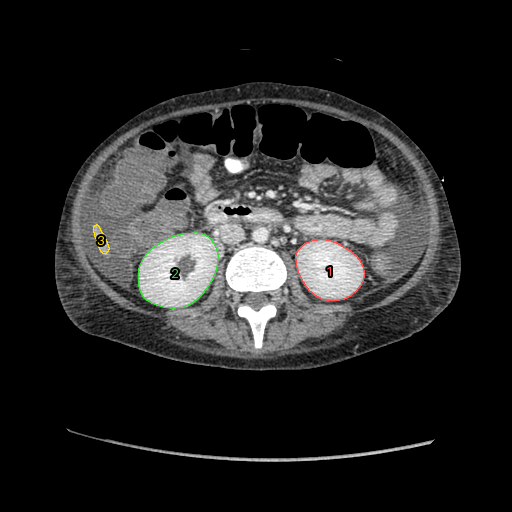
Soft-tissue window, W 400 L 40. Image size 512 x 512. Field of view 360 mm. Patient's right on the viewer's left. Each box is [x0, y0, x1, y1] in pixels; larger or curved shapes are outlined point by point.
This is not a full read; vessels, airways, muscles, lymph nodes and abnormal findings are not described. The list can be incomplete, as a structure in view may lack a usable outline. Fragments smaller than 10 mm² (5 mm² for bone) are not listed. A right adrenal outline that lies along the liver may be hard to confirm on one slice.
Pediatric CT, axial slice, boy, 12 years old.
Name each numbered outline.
1: left kidney
2: right kidney
3: liver
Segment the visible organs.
| Organ or tissue | Where |
|---|---|
| Liver | outline 96,224 99,226 107,241 109,249 106,253 102,253 100,251 96,242 93,232 93,226; area 1.4 cm² |
| Duodenum | [207, 203, 283, 226]; area 6.9 cm² |
| Small bowel | [190, 152, 220, 205]; [223, 158, 250, 173]; outline 303,163 332,165 348,170 378,166 393,186 398,199 398,202 391,206 398,220 391,242 377,248 346,239 305,235 296,230 291,219 299,214 338,214 352,219 379,218 371,209 357,209 352,205 370,194 368,183 363,178 359,183 352,183 340,174 332,175 321,182 316,192 298,184; area 31.5 cm² |
| Large bowel | outline 256,102 288,103 360,122 373,134 377,160 366,167 344,168 332,163 259,156 220,157 206,149 181,147 178,162 165,175 165,187 180,186 187,192 190,200 187,224 135,257 117,255 112,238 126,219 110,217 102,205 101,194 122,151 158,122; [370, 250, 391, 278]; area 90.0 cm² |
| Right kidney | outline 194,232 208,236 218,254 216,270 207,288 196,300 183,307 163,307 146,300 138,286 138,268 145,254 171,236; area 23.5 cm² |
| Left kidney | outline 316,239 336,242 350,250 360,260 364,270 363,281 350,296 339,300 321,299 309,291 302,281 296,267 295,255 304,243; area 16.2 cm² |
| Bone | [226, 247, 286, 291]; outline 266,305 273,305 276,309 276,312 275,315 270,317 266,321 263,329 264,330 262,343 261,346 257,348 255,346 254,335 249,321 245,317 240,316 237,311 239,307 247,306 257,313 |
| Body surface (skin) | outline 251,82 309,86 350,98 393,122 425,155 447,199 459,247 460,272 450,302 422,329 393,343 328,365 255,370 198,365 161,357 87,333 69,318 56,286 54,254 64,202 85,160 115,130 160,102 |